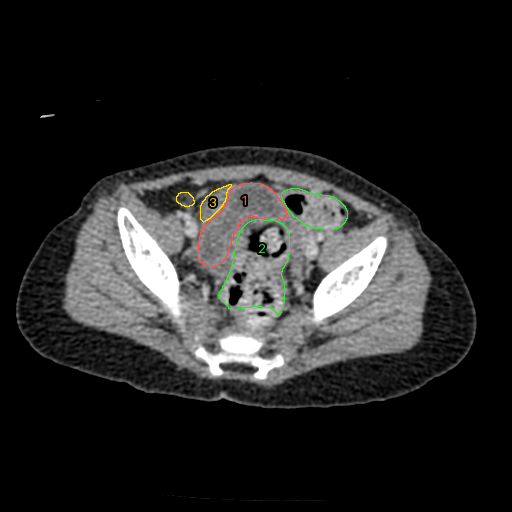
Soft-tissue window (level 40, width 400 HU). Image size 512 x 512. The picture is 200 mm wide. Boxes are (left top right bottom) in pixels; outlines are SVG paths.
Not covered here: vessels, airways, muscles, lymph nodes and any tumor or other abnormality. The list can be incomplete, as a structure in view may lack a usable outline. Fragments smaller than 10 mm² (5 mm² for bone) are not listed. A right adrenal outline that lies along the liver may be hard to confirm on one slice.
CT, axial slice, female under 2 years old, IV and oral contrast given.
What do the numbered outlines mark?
1: bladder
2: large bowel
3: small bowel
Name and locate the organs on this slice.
[{"structure": "small bowel", "location": ["(176 192 194 206)", "(200 184 231 222)"]},
{"structure": "large bowel", "location": ["outline M255 219L280 222L289 234V254L281 272L285 288L284 303L279 315L271 308L261 306L230 309L218 296L232 265L238 234L247 222Z", "(281 188 347 229)"]},
{"structure": "bladder", "location": ["outline M250 182L260 183L270 188L281 201L286 210V216L283 219L246 217L236 228L227 255L221 263L211 266L200 262L197 250L202 228L223 208L233 187Z"]},
{"structure": "rectum", "location": ["(234 309 274 332)"]},
{"structure": "bone", "location": ["outline M121 208H125L133 216L173 266L178 281V315H175L139 278L131 266L123 247L118 225V212Z", "outline M234 335L247 338L250 337L261 343L259 348L249 355L252 358L257 357L262 360L271 361L280 355L283 359V363L279 366L272 367L267 372L265 377L257 378L254 375L259 368L251 361L231 359L221 361L218 364V367L222 372L220 374H213L210 371L209 364L202 357L196 355V351L201 347L211 356H217L219 354L229 356L230 353L222 347L221 340Z", "outline M378 237L385 239L386 246L374 274L364 289L340 310L318 321L315 320L314 294L323 279Z"]},
{"structure": "body surface (skin)", "location": ["outline M227 145L284 147L323 156L356 172L405 204L454 263L471 296L475 330L462 359L421 387L390 399L322 408H267L143 391L66 367L33 348L17 320L20 283L41 242L88 191L116 172Z"]}]